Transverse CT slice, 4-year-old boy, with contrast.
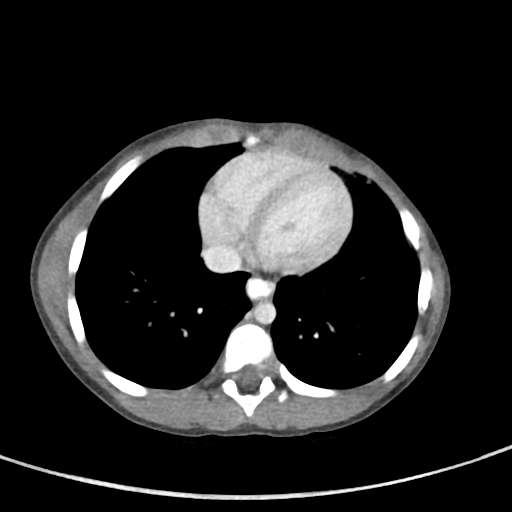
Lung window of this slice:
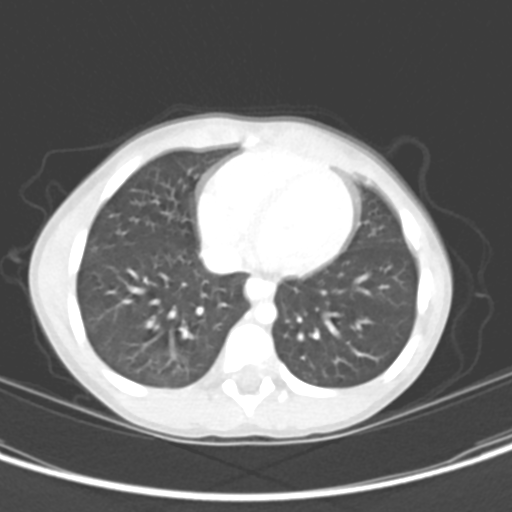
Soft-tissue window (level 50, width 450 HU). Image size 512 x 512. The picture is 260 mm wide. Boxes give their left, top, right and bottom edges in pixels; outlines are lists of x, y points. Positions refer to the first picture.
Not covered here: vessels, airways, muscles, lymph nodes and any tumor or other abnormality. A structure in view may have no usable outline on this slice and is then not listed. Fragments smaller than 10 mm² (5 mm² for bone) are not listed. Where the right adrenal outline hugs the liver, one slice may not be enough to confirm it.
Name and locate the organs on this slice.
| Label | Position |
|---|---|
| Right lung | outline (234, 145) (238, 146) (238, 151) (211, 168) (199, 183) (195, 208) (199, 257) (205, 268) (214, 274) (244, 272) (247, 275) (243, 293) (249, 308) (229, 330) (208, 371) (196, 381) (183, 387) (152, 387) (133, 381) (111, 369) (96, 354) (86, 336) (76, 297) (76, 276) (90, 226) (101, 206) (117, 189) (156, 156) (180, 148) (204, 150); about 71.0 cm² on this slice |
| Heart | outline (258, 149) (288, 153) (321, 164) (341, 180) (349, 195) (351, 223) (345, 238) (333, 255) (304, 273) (290, 274) (257, 267) (246, 262) (235, 247) (228, 244) (206, 245) (203, 240) (199, 202) (206, 186) (230, 161); about 37.5 cm² on this slice |
| Spinal canal | left=240, top=365, right=260, bottom=392 |
| Esophagus | left=246, top=276, right=274, bottom=301; about 1.5 cm² on this slice |
| Left lung | outline (356, 182) (376, 189) (399, 218) (405, 243) (417, 262) (415, 320) (407, 342) (382, 373) (351, 387) (321, 387) (298, 378) (278, 357) (272, 337) (272, 325) (278, 316) (274, 296) (285, 278) (310, 275) (331, 262) (345, 247) (360, 224) (360, 195) with a hole (326, 319) (337, 330) (336, 335) (327, 328); about 47.5 cm² on this slice |
| Skeleton | left=68, top=297, right=83, bottom=342; left=69, top=231, right=85, bottom=272; outline (135, 158) (138, 158) (138, 160) (133, 170) (115, 189) (102, 198) (103, 191) (112, 176) (122, 166); outline (103, 371) (111, 372) (141, 386) (145, 389) (145, 394) (136, 396) (123, 392) (105, 376); outline (267, 376) (271, 380) (274, 388) (260, 401) (254, 408) (250, 416) (248, 416) (244, 409) (224, 391) (222, 386) (226, 380) (230, 379) (234, 382) (237, 392) (240, 395) (256, 396) (260, 393) (260, 385) (262, 380); left=224, top=324, right=271, bottom=371; outline (280, 365) (283, 365) (293, 377) (301, 382) (317, 388) (331, 390) (334, 393) (333, 395) (325, 397) (315, 397) (295, 392) (281, 376) (279, 370); outline (416, 336) (418, 339) (417, 345) (409, 361) (395, 376) (389, 380) (386, 380) (385, 375) (387, 371) (409, 342); outline (404, 210) (406, 210) (412, 216) (419, 228) (419, 245) (417, 248) (414, 246) (405, 232) (400, 213); left=418, top=270, right=432, bottom=310 |
| Outer skin contour | outline (201, 118) (297, 122) (334, 134) (381, 164) (431, 226) (449, 273) (450, 293) (445, 321) (418, 374) (394, 398) (367, 417) (340, 429) (292, 437) (193, 437) (166, 433) (135, 423) (108, 406) (74, 375) (50, 341) (36, 311) (30, 285) (34, 251) (49, 221) (95, 171) (126, 145) (159, 128) |